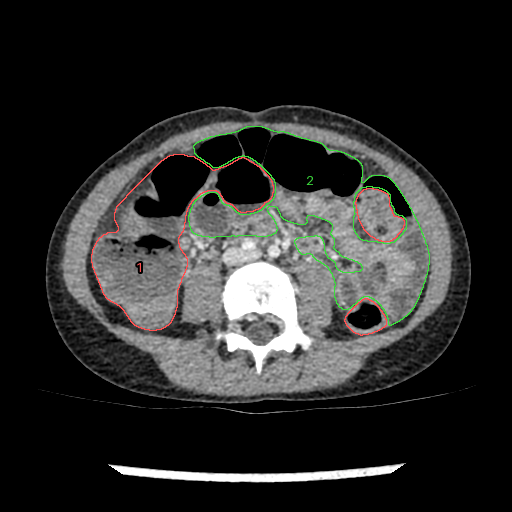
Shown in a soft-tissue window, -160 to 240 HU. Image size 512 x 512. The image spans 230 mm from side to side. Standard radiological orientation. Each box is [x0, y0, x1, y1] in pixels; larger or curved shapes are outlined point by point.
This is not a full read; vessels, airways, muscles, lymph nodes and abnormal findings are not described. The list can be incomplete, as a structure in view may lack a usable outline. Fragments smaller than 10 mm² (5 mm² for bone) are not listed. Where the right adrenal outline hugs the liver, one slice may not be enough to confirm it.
Axial CT image, girl aged 5, IV contrast given.
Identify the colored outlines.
1: large intestine
2: small intestine
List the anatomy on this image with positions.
| Organ or tissue | Where |
|---|---|
| Small intestine | outline 246,126 262,126 320,142 330,150 341,151 357,159 362,165 362,182 371,175 384,175 395,183 419,224 429,253 423,287 406,316 389,325 384,310 368,296 348,309 338,306 330,271 311,254 301,254 294,240 320,236 327,256 339,270 353,272 362,267 333,248 332,225 319,217 308,215 305,224 297,224 283,219 276,207 269,206 267,210 277,227 271,235 209,237 191,231 188,215 192,204 207,192 216,192 224,204 240,214 256,212 273,198 274,180 251,158 243,155 219,167 212,167 194,153 196,142 with a hole 367,186 385,190 390,195 394,212 406,220 405,229 393,242 363,240 353,228 355,194 |
| Large intestine | outline 173,154 194,156 213,170 244,157 269,176 273,192 260,208 246,212 226,203 215,190 205,191 191,202 178,238 187,266 177,290 175,314 165,327 149,330 134,325 118,305 105,297 92,267 91,254 99,237 118,229 114,220 116,206 161,160; [344, 298, 386, 335]; [355, 188, 404, 241] |
| Bones | outline 257,262 272,266 287,277 293,290 297,325 310,340 306,348 297,342 290,352 271,349 262,359 259,372 252,352 239,347 228,350 225,335 236,333 246,337 254,345 264,346 285,330 284,321 271,312 256,311 230,319 223,301 223,293 230,276 236,270 |
| Skin surface | outline 285,105 322,108 370,126 419,162 447,194 463,227 470,263 465,309 448,345 431,364 400,383 364,395 323,401 204,403 162,399 129,391 91,371 71,352 58,332 46,290 50,240 74,193 114,153 148,128 170,117 211,107 258,111 |